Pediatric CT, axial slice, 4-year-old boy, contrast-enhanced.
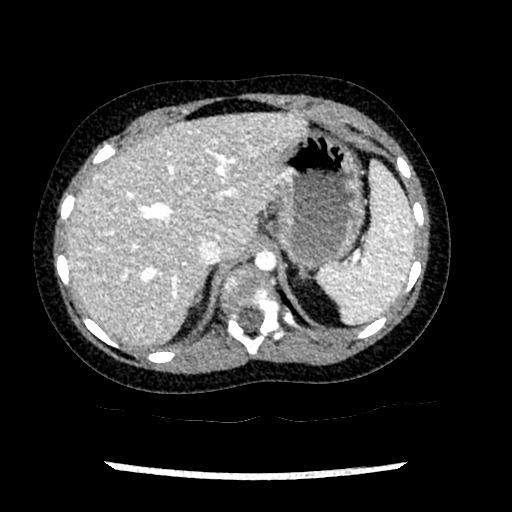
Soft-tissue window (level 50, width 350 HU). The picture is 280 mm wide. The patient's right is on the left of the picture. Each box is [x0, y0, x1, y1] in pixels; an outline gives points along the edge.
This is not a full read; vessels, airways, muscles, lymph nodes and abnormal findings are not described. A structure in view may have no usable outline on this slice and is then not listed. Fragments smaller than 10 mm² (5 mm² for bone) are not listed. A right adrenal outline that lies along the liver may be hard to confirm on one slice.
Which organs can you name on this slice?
Vertebral canal, liver, spleen, stomach, right adrenal and left adrenal.
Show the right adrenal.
Outline 210,268 211,269 207,274 202,286 202,298 198,303 196,303 195,299 200,281 207,270.
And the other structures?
- Vertebral canal: outline 245,306 252,306 259,311 261,316 261,323 257,330 247,330 239,322 238,313
- Liver: outline 248,113 296,115 306,123 275,153 275,189 259,214 253,243 242,255 215,263 204,271 178,329 168,341 154,346 136,346 113,337 86,310 70,277 67,231 81,188 113,154 148,132 191,120
- Spleen: outline 372,160 377,160 389,172 407,200 414,221 414,246 407,275 393,303 369,321 349,324 341,318 337,303 319,284 316,274 326,264 355,261 366,242 371,226 369,166
- Stomach: outline 307,128 327,133 352,152 359,170 364,204 363,222 350,249 342,257 312,269 293,262 276,234 280,196 276,156 287,142
- Left adrenal: [298, 265, 307, 279]
- Bone: [57, 255, 68, 283]; [61, 195, 74, 219]; outline 86,319 90,319 96,323 117,346 116,347 106,343 92,333 86,327 84,322; [93, 144, 114, 163]; [149, 351, 173, 363]; outline 259,290 264,290 265,297 275,302 277,305 277,327 267,332 263,336 263,339 258,345 255,353 250,353 248,349 228,331 228,324 230,320 233,320 242,329 242,335 250,340 254,340 263,335 260,331 260,328 264,320 265,312 260,307 260,304 257,302 258,300 256,295; [275, 333, 282, 338]; [284, 313, 293, 323]; [358, 318, 385, 338]; [397, 157, 410, 177]; [406, 262, 421, 290]; [413, 202, 424, 225]
- Body surface (skin): outline 275,74 330,76 357,84 388,104 420,145 443,194 450,238 447,282 432,319 420,336 394,360 371,373 344,381 266,381 215,391 169,394 131,388 103,376 87,365 57,332 46,313 36,281 33,255 36,217 46,183 62,148 90,113 136,88 173,80 235,80